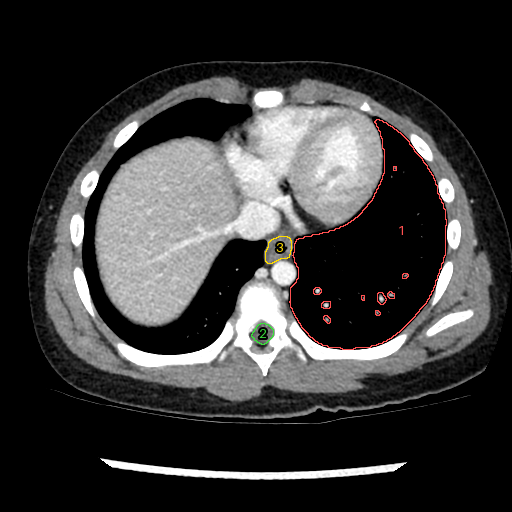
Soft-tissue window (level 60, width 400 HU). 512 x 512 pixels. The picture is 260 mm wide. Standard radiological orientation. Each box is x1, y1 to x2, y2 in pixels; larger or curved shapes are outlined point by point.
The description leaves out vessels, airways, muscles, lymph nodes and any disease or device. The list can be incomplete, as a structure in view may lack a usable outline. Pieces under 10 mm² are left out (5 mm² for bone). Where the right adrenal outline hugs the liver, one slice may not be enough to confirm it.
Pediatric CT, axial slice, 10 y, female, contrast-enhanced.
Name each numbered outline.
1: left lung
2: vertebral canal
3: esophagus
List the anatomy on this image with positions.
[{"structure": "vertebral canal", "location": ["x1=251 y1=323 x2=273 y2=344"]},
{"structure": "right lung", "location": ["outline [199, 98, 246, 106, 250, 112, 230, 123, 216, 138, 197, 133, 168, 137, 140, 148, 118, 164, 101, 194, 93, 223, 93, 260, 101, 290, 114, 311, 131, 326, 157, 330, 171, 326, 184, 316, 231, 242, 263, 241, 263, 261, 237, 290, 233, 309, 219, 334, 208, 345, 182, 353, 155, 353, 140, 349, 121, 337, 96, 307, 86, 278, 82, 252, 86, 209, 105, 168, 141, 126, 170, 108]"]},
{"structure": "left lung", "location": ["outline [376, 119, 400, 132, 433, 175, 445, 209, 445, 255, 429, 298, 399, 332, 370, 347, 328, 347, 308, 335, 290, 307, 290, 287, 298, 277, 292, 255, 294, 243, 298, 238, 346, 224, 372, 199, 384, 172, 384, 150, 374, 122]"]},
{"structure": "heart", "location": ["outline [298, 105, 339, 106, 364, 114, 373, 124, 380, 141, 382, 161, 378, 181, 359, 210, 335, 227, 301, 235, 280, 210, 277, 231, 259, 239, 243, 237, 234, 226, 241, 203, 226, 163, 226, 137, 256, 114]"]},
{"structure": "esophagus", "location": ["x1=265 y1=236 x2=291 y2=263"]},
{"structure": "liver", "location": ["outline [183, 139, 205, 140, 217, 148, 233, 185, 238, 208, 226, 225, 223, 242, 186, 305, 171, 319, 160, 324, 148, 324, 121, 311, 106, 289, 96, 253, 98, 217, 110, 183, 125, 163, 154, 147]"]},
{"structure": "bone", "location": ["x1=69 y1=214 x2=83 y2=245", "outline [77, 267, 82, 271, 84, 275, 88, 288, 90, 303, 93, 310, 93, 315, 86, 309, 77, 292, 73, 279, 73, 271]", "x1=80 y1=171 x2=98 y2=196", "x1=114 y1=121 x2=137 y2=147", "outline [228, 322, 233, 327, 231, 338, 208, 362, 170, 364, 157, 367, 141, 366, 126, 358, 120, 352, 117, 346, 119, 343, 122, 343, 142, 352, 158, 355, 188, 354, 206, 348, 212, 344, 220, 336]", "outline [258, 284, 271, 288, 274, 291, 274, 295, 279, 303, 278, 309, 287, 323, 285, 333, 292, 344, 291, 347, 288, 345, 284, 346, 278, 351, 265, 375, 258, 364, 240, 346, 234, 345, 237, 337, 235, 324, 241, 313, 240, 300, 248, 287] with a hole [260, 319, 263, 319, 274, 328, 274, 335, 269, 341, 269, 344, 274, 349, 269, 353, 255, 354, 249, 350, 252, 342, 248, 332]", "x1=254 y1=91 x2=282 y2=107", "outline [294, 321, 305, 335, 313, 342, 325, 348, 337, 350, 361, 350, 372, 348, 384, 344, 402, 334, 405, 334, 406, 337, 403, 343, 393, 353, 382, 358, 371, 360, 360, 360, 353, 358, 316, 359, 312, 357, 290, 333, 289, 327]", "x1=299 y1=350 x2=304 y2=359", "x1=360 y1=102 x2=369 y2=110", "x1=411 y1=134 x2=432 y2=160", "outline [468, 310, 472, 312, 472, 314, 468, 318, 442, 329, 432, 335, 427, 335, 426, 332, 444, 316, 450, 313]", "outline [447, 262, 452, 263, 452, 275, 444, 292, 439, 299, 433, 304, 432, 302, 435, 295, 438, 278, 443, 267]", "x1=439 y1=178 x2=454 y2=202", "x1=447 y1=219 x2=461 y2=248"]},
{"structure": "body surface (skin)", "location": ["outline [291, 60, 349, 64, 393, 78, 437, 105, 469, 142, 510, 225, 511, 240, 510, 300, 483, 368, 463, 384, 421, 399, 364, 411, 318, 413, 287, 419, 171, 417, 117, 405, 69, 385, 53, 369, 36, 337, 29, 302, 27, 258, 40, 199, 73, 135, 110, 99, 139, 80, 166, 68, 210, 61]"]}]